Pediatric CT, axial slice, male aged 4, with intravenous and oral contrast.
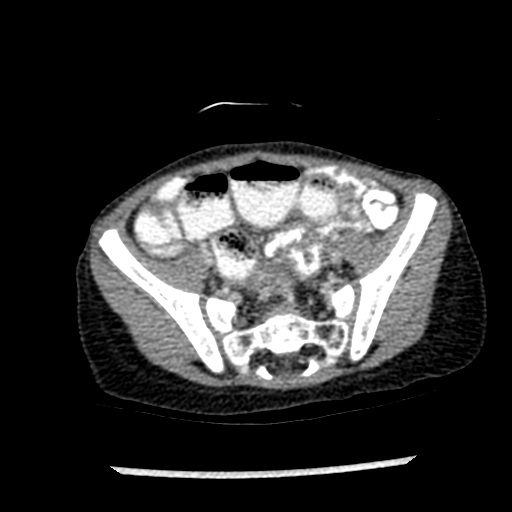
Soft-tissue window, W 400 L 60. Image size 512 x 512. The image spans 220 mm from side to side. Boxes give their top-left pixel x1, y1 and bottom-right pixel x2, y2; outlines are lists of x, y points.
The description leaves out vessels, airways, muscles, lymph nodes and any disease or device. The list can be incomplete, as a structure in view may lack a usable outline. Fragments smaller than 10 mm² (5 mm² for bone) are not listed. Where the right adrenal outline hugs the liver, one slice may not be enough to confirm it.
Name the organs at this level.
Small intestine and large intestine.
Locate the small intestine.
At x1=140 y1=244 x2=187 y2=258; outline [330, 164, 353, 168, 385, 184, 397, 197, 397, 218, 381, 232, 332, 229, 326, 237, 320, 267, 307, 279, 297, 280, 288, 265, 261, 260, 263, 239, 297, 219, 322, 227, 340, 217, 343, 209, 340, 183, 327, 173, 315, 170, 307, 172, 309, 167].
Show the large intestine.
Outline [260, 157, 298, 165, 307, 176, 320, 174, 332, 180, 341, 193, 338, 214, 320, 224, 295, 215, 265, 231, 259, 240, 255, 270, 248, 278, 237, 282, 229, 281, 220, 274, 210, 245, 202, 239, 164, 246, 137, 240, 134, 228, 140, 212, 169, 180, 221, 170].
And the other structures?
- Bones: outline [110, 229, 117, 231, 128, 251, 149, 272, 176, 289, 196, 293, 199, 296, 198, 305, 202, 318, 214, 337, 222, 360, 220, 371, 212, 370, 205, 363, 168, 312, 110, 259, 99, 243, 104, 232]; x1=206 y1=298 x2=235 y2=333; outline [285, 314, 292, 314, 313, 322, 330, 319, 344, 322, 348, 328, 343, 349, 339, 354, 331, 355, 330, 357, 334, 360, 328, 363, 328, 353, 319, 343, 305, 342, 296, 350, 280, 353, 267, 347, 256, 346, 248, 356, 245, 371, 242, 370, 242, 365, 235, 364, 230, 359, 224, 348, 225, 336, 234, 331, 249, 330, 276, 315]; x1=256 y1=366 x2=271 y2=379; x1=303 y1=359 x2=319 y2=376; x1=330 y1=285 x2=354 y2=318; outline [419, 193, 425, 193, 435, 200, 432, 216, 420, 242, 396, 280, 367, 349, 358, 359, 353, 359, 350, 348, 361, 295, 359, 281, 377, 268, 389, 255, 410, 218, 416, 194]
- Skin surface: outline [277, 141, 314, 144, 413, 172, 434, 181, 449, 195, 463, 219, 483, 276, 487, 325, 477, 355, 458, 371, 402, 389, 244, 416, 189, 414, 125, 401, 106, 393, 87, 365, 76, 319, 76, 269, 95, 218, 125, 190, 184, 156, 218, 145]